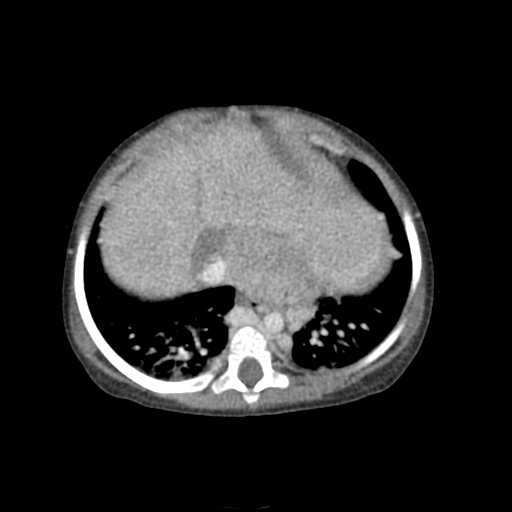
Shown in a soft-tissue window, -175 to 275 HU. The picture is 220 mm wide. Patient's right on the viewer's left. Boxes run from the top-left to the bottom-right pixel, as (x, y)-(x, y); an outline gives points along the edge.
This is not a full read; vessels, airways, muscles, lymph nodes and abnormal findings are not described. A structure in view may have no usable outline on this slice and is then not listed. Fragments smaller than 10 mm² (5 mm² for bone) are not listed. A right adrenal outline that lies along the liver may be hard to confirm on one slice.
Pediatric CT, axial slice, boy under 2 years old, IV contrast given.
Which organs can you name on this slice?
Vertebral canal, right lung, left lung, heart, esophagus, liver and spleen.
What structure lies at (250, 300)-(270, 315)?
Esophagus.
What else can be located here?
Vertebral canal: (238, 358)-(261, 385)
Right lung: outline (93, 237) (109, 280) (129, 296) (143, 302) (167, 301) (213, 288) (232, 288) (233, 303) (222, 316) (227, 329) (223, 348) (208, 357) (197, 372) (184, 373) (175, 368) (167, 376) (147, 372) (122, 357) (98, 328) (86, 297) (84, 261) with a hole (190, 327) (197, 330) (202, 345) (208, 350) (206, 356) (194, 350) with a hole (180, 344) (187, 344) (194, 353) (185, 364) (173, 359) (169, 350) (172, 345)
Left lung: outline (353, 160) (376, 175) (397, 210) (409, 247) (409, 288) (397, 321) (367, 353) (344, 366) (309, 369) (299, 366) (292, 357) (293, 335) (316, 315) (325, 299) (338, 302) (344, 296) (369, 292) (401, 256) (392, 242) (385, 215) (355, 186) (348, 171) (348, 164) with a hole (321, 328) (326, 333) (320, 336) (319, 344) (312, 344) (309, 341) (311, 333)
Heart: outline (315, 154) (325, 158) (337, 170) (339, 174) (339, 180) (334, 185) (319, 185) (314, 180) (308, 167) (308, 162) (310, 157)
Liver: outline (230, 125) (258, 131) (280, 167) (291, 177) (318, 190) (364, 204) (372, 211) (381, 228) (384, 248) (377, 269) (365, 285) (344, 289) (238, 277) (227, 271) (228, 265) (219, 252) (211, 254) (203, 262) (191, 288) (166, 297) (141, 295) (112, 277) (104, 261) (101, 237) (114, 196) (123, 180) (142, 158) (159, 146) (196, 132)
Spleen: outline (382, 221) (385, 221) (387, 225) (391, 246) (391, 264) (389, 271) (383, 279) (370, 291) (357, 295) (343, 294) (342, 291) (355, 291) (364, 288) (373, 279) (380, 267) (386, 249) (384, 231) (380, 223)
Bone: outline (82, 236) (84, 239) (82, 264) (83, 292) (89, 314) (105, 342) (128, 365) (157, 380) (179, 382) (209, 373) (212, 377) (203, 388) (193, 392) (181, 393) (160, 393) (153, 391) (129, 378) (103, 354) (85, 326) (76, 299) (74, 287) (75, 263); outline (245, 326) (251, 327) (263, 336) (266, 342) (265, 349) (269, 352) (273, 374) (275, 376) (277, 374) (284, 375) (288, 380) (288, 384) (285, 387) (269, 386) (260, 390) (257, 400) (252, 403) (245, 399) (244, 392) (234, 388) (224, 389) (218, 393) (212, 388) (213, 384) (217, 383) (228, 369) (228, 357) (232, 352) (231, 343) (233, 336) with a hole (245, 356) (256, 358) (264, 372) (263, 377) (255, 385) (251, 394) (236, 374) (237, 367); outline (400, 326) (402, 327) (401, 329) (390, 345) (375, 358) (365, 363) (365, 360); outline (406, 214) (409, 216) (413, 225) (420, 252) (421, 263) (419, 277) (414, 288) (412, 253) (404, 219)
Body surface (skin): outline (228, 104) (286, 105) (328, 117) (368, 142) (411, 194) (429, 245) (433, 271) (432, 306) (415, 356) (403, 373) (386, 388) (347, 403) (288, 413) (237, 417) (196, 415) (148, 407) (105, 391) (89, 376) (74, 353) (64, 324) (63, 282) (72, 225) (94, 173) (123, 140) (152, 120) (182, 108)